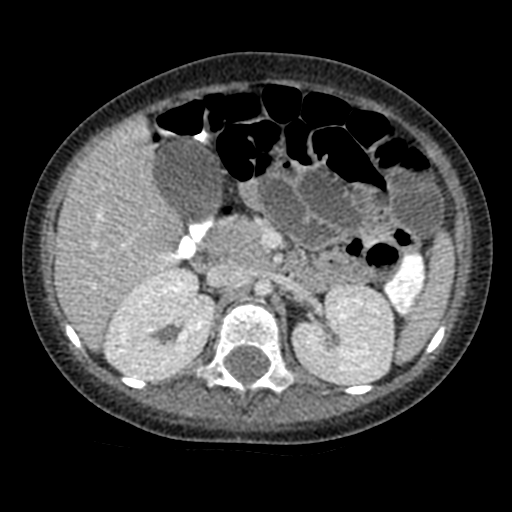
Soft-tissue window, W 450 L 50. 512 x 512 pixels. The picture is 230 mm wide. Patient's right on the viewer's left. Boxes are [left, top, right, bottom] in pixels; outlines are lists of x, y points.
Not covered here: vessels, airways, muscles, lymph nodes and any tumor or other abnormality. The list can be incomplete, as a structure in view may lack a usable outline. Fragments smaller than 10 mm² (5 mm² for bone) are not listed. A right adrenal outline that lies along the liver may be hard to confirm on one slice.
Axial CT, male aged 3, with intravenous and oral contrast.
Anatomy:
Liver: outline 138,117 145,124 153,150 150,170 153,186 181,219 183,229 174,250 175,262 126,290 107,319 101,343 94,354 67,320 56,295 54,254 57,224 64,196 83,159; about 35.7 cm² on this slice. The right kidney is at outline 178,267 193,271 199,280 198,292 208,294 215,303 205,348 194,360 162,381 138,379 118,372 102,350 114,312 136,284; about 18.7 cm² on this slice. Large intestine at outline 214,91 222,92 225,95 207,112 205,119 207,137 203,143 186,137 171,136 158,146 154,146 151,139 151,132 154,116 158,112 182,100; outline 223,204 234,204 239,210 238,218 230,223 214,223 208,229 203,239 196,246 193,254 185,260 179,259 176,256 177,245 188,226 193,223 203,222 209,219 217,212; [383, 253, 424, 315]; about 10.5 cm² on this slice. Gallbladder: outline 177,140 192,140 198,143 214,153 220,163 219,205 211,215 198,221 190,221 178,213 163,197 153,178 156,154 162,147; about 8.9 cm² on this slice. Duodenum: outline 216,225 225,225 229,228 229,234 227,239 227,252 222,259 208,270 204,272 198,272 194,268 190,260 197,253 199,246 207,238 211,229; about 2.3 cm² on this slice. Small intestine at outline 263,82 324,90 368,104 395,121 428,155 443,199 443,227 418,249 403,253 397,269 379,287 348,282 315,291 295,280 285,269 290,238 269,218 243,202 235,182 224,172 220,156 206,144 209,111 229,93; about 67.6 cm² on this slice. Spinal canal: [225, 349, 266, 381]. Pancreas: [229, 220, 269, 268]; about 2.7 cm² on this slice. Left kidney: outline 346,284 367,286 387,299 394,316 395,335 391,367 386,375 367,383 341,386 307,371 297,360 290,338 297,324 317,321 338,344 339,337 325,318 324,296 330,289; about 15.9 cm² on this slice. Spleen: outline 440,231 451,236 454,251 453,280 447,304 437,327 423,347 408,362 400,365 395,360 398,339 402,328 415,310 426,288 432,243 435,234; about 7.0 cm² on this slice. Skeleton: [66, 325, 80, 347]; [122, 377, 144, 388]; outline 249,304 263,308 275,322 279,355 284,368 292,377 292,383 287,389 276,391 265,386 252,387 269,370 271,361 261,348 246,343 235,345 222,360 223,366 243,389 221,384 211,388 204,378 197,376 197,371 209,365 216,355 224,318 238,306; [346, 385, 371, 394]; [427, 327, 443, 351]. Outer skin contour at outline 243,51 303,54 335,60 395,86 432,114 453,137 472,166 487,204 492,236 491,275 485,306 467,348 443,380 414,405 365,431 332,441 304,445 194,443 168,439 135,427 96,406 66,379 44,348 26,302 22,277 26,215 36,184 62,142 93,112 133,86 195,60.